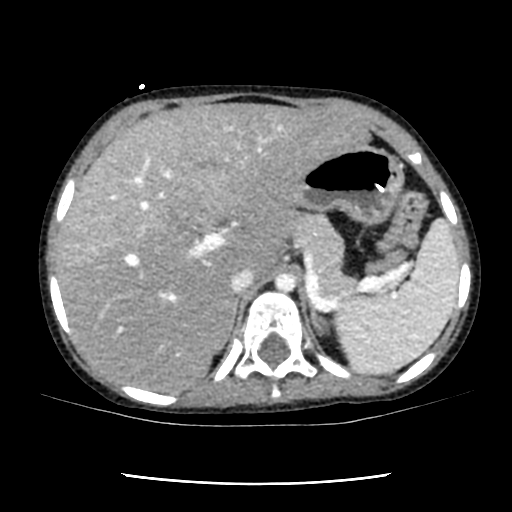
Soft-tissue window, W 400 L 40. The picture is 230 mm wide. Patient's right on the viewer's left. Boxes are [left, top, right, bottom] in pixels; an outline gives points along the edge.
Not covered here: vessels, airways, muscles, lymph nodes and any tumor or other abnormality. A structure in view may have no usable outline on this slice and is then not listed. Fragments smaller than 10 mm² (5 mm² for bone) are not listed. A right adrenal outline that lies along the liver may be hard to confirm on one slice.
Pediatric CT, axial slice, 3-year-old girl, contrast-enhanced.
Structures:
Spinal canal: [259, 333, 289, 367]
Liver: outline 216,104 271,105 326,113 366,126 372,137 366,143 339,147 322,155 296,176 291,187 291,213 286,224 287,247 263,275 257,277 246,268 230,277 228,283 233,299 229,320 199,383 179,393 163,394 111,381 86,362 70,331 55,271 56,246 62,224 88,168 121,132 153,114
Spleen: outline 441,217 449,227 458,260 457,294 447,321 419,356 393,373 377,376 356,374 336,337 334,315 337,305 359,294 388,295 395,300 398,289 411,278 424,236 432,222
Stomach: outline 359,145 387,152 404,175 399,197 386,221 363,225 338,208 312,210 292,204 292,190 303,170 331,152
Pancreas: outline 294,210 323,213 343,237 341,270 356,280 355,286 344,297 329,299 319,294 319,281 313,266 314,254 310,249 302,249 294,242 288,231 288,223
Small intestine: [346, 224, 356, 236]
Large intestine: outline 409,187 418,189 428,197 428,205 419,227 419,243 407,259 391,269 380,274 365,273 363,271 364,263 378,258 375,249 376,241 391,225 402,193
Right adrenal gland: [228, 297, 238, 333]
Left adrenal gland: [306, 299, 330, 336]
Bones: [50, 277, 69, 331]; [56, 180, 74, 220]; outline 127,386 160,395 170,396 173,397 175,400 168,404 155,404 144,402 133,398 127,394 123,389; [215, 339, 242, 380]; outline 269,292 281,293 294,303 301,325 301,354 315,369 313,375 289,371 282,377 277,377 253,370 242,377 236,373 236,368 246,352 244,330 250,308 258,297 with a hole 269,331 275,331 285,336 291,345 290,357 278,367 266,366 256,356 257,341; [318, 356, 348, 377]; [398, 354, 433, 382]; [408, 153, 421, 163]; [440, 192, 457, 223]; [458, 264, 470, 306]
Skin surface: outline 212,84 299,86 359,94 396,112 434,153 469,214 479,251 480,285 475,316 463,344 444,370 429,383 407,396 385,402 335,405 278,414 181,416 117,405 90,388 67,364 46,321 38,272 42,221 60,173 88,129 122,100 162,88